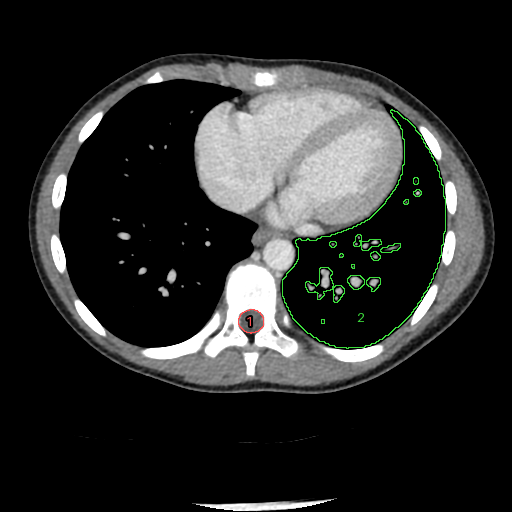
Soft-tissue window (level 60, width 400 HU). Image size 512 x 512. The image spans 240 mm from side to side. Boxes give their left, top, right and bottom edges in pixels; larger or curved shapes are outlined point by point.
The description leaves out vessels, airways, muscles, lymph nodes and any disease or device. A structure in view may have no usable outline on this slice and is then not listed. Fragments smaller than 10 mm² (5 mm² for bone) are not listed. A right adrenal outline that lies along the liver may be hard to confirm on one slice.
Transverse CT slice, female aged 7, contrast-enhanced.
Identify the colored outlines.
1: spinal canal
2: left lung
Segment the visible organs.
| Label | Position |
|---|---|
| Right lung | outline (171, 80) (203, 82) (237, 91) (237, 94) (210, 107) (199, 120) (193, 136) (193, 169) (198, 188) (214, 206) (252, 222) (255, 228) (249, 238) (249, 254) (227, 270) (219, 297) (206, 321) (182, 341) (170, 345) (139, 345) (113, 333) (80, 298) (66, 264) (60, 238) (60, 216) (72, 165) (82, 145) (102, 119) (137, 88) with a hole (117, 231) (128, 231) (132, 238) (120, 240) (114, 235) with a hole (171, 267) (178, 271) (176, 288) (170, 290) (168, 298) (163, 298) (157, 287) (165, 283) (165, 274) |
| Heart | outline (286, 85) (327, 85) (369, 95) (384, 106) (397, 126) (402, 145) (399, 173) (386, 197) (363, 219) (320, 235) (295, 235) (225, 209) (204, 193) (194, 161) (195, 136) (204, 115) (221, 102) (249, 91) |
| Spinal canal | left=238, top=309, right=263, bottom=333 |
| Esophagus | left=251, top=226, right=273, bottom=247 |
| Left lung | outline (391, 109) (415, 127) (437, 165) (445, 198) (441, 255) (427, 290) (398, 327) (364, 347) (335, 347) (307, 333) (292, 318) (282, 296) (282, 279) (298, 258) (296, 239) (315, 240) (363, 222) (395, 188) (404, 163) (404, 140) with a hole (370, 239) (379, 239) (381, 243) (363, 250) (361, 242) with a hole (321, 267) (332, 272) (333, 285) (318, 299) (318, 293) (309, 292) (305, 283) (308, 281) (316, 286) with a hole (351, 275) (359, 275) (364, 283) (354, 289) (347, 281) with a hole (370, 277) (380, 279) (373, 291) (366, 283) with a hole (336, 285) (340, 285) (344, 292) (335, 302) (333, 288) |
| Bones | left=50, top=235, right=65, bottom=272; left=52, top=174, right=65, bottom=207; left=75, top=300, right=105, bottom=335; left=79, top=112, right=101, bottom=141; outline (217, 313) (219, 315) (219, 324) (203, 340) (196, 351) (167, 359) (152, 358) (148, 357) (143, 353) (144, 350) (149, 348) (172, 346) (188, 340) (200, 332); left=148, top=72, right=162, bottom=82; outline (248, 264) (265, 268) (274, 280) (275, 323) (285, 336) (297, 344) (296, 351) (289, 356) (270, 347) (256, 345) (255, 335) (264, 326) (264, 317) (261, 312) (252, 308) (238, 315) (238, 327) (247, 338) (244, 345) (226, 346) (213, 357) (205, 352) (206, 346) (222, 330) (226, 320) (228, 309) (226, 292) (230, 275) (239, 266); left=244, top=352, right=258, bottom=375; left=255, top=72, right=275, bottom=85; left=284, top=316, right=287, bottom=323; outline (376, 345) (380, 345) (382, 347) (382, 350) (374, 357) (359, 362) (342, 361) (326, 351) (325, 349) (331, 348) (340, 350) (355, 350); left=411, top=285, right=437, bottom=324; left=420, top=127, right=441, bottom=159; left=442, top=231, right=455, bottom=264; left=445, top=182, right=456, bottom=213 |
| Skin surface | outline (189, 53) (315, 59) (358, 66) (393, 81) (437, 116) (461, 144) (477, 170) (493, 218) (494, 245) (489, 269) (462, 314) (434, 339) (391, 369) (357, 385) (325, 393) (191, 390) (131, 370) (81, 337) (50, 299) (32, 256) (28, 218) (37, 174) (60, 133) (96, 94) (148, 62) |